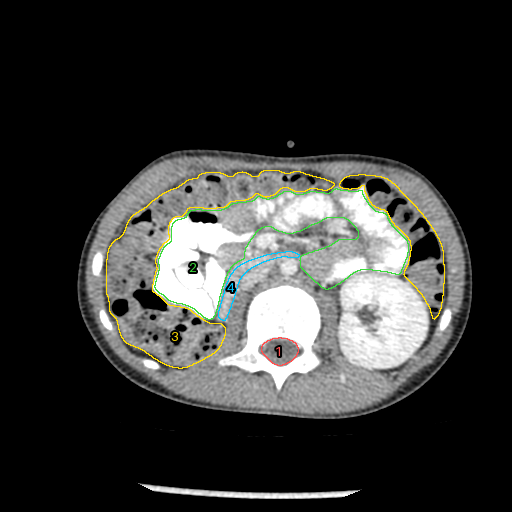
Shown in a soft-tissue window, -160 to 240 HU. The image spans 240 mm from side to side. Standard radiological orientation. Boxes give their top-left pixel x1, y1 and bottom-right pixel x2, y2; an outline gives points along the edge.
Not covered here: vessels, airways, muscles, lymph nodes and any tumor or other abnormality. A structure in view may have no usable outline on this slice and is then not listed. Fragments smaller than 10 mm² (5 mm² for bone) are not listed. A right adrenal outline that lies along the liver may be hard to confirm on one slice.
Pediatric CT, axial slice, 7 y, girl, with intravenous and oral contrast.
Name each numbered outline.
1: spinal canal
2: small intestine
3: large intestine
4: duodenum
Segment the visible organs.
- Large intestine: outline [263, 170, 300, 171, 329, 180, 334, 185, 327, 190, 310, 188, 305, 191, 283, 187, 273, 195, 265, 197, 256, 193, 245, 200, 231, 201, 224, 207, 190, 207, 182, 216, 171, 220, 169, 239, 155, 259, 157, 269, 152, 290, 170, 305, 188, 308, 210, 323, 221, 323, 225, 327, 225, 335, 219, 348, 192, 365, 178, 368, 126, 343, 109, 311, 106, 259, 109, 246, 123, 233, 130, 217, 162, 193, 201, 173, 220, 172, 232, 176, 242, 171, 257, 176]; outline [358, 174, 381, 176, 394, 183, 423, 214, 439, 238, 443, 250, 444, 283, 441, 308, 434, 319, 422, 295, 403, 274, 411, 249, 408, 238, 394, 225, 386, 211, 371, 204, 363, 185, 351, 189, 339, 186, 344, 177]
- Small intestine: outline [335, 188, 362, 190, 368, 203, 376, 211, 385, 213, 407, 240, 407, 257, 399, 274, 361, 269, 331, 288, 321, 287, 300, 267, 300, 256, 338, 239, 355, 239, 358, 236, 358, 231, 347, 219, 327, 217, 293, 233, 270, 226, 259, 229, 245, 248, 244, 258, 227, 273, 211, 319, 187, 305, 168, 300, 155, 289, 158, 258, 171, 240, 172, 223, 185, 217, 190, 210, 220, 210, 232, 203, 251, 201, 257, 196, 272, 198, 283, 191, 328, 193]
- Duodenum: outline [285, 251, 295, 252, 299, 254, 299, 256, 277, 257, 264, 261, 249, 269, 239, 280, 227, 317, 225, 320, 220, 319, 218, 317, 218, 310, 226, 283, 233, 270, 237, 266, 248, 260, 266, 254]
- Spinal canal: outline [278, 337, 292, 340, 296, 343, 298, 347, 298, 352, 296, 356, 291, 361, 282, 365, 272, 363, 261, 351, 261, 346, 264, 342, 272, 338]
- Left kidney: outline [369, 272, 404, 281, 418, 295, 427, 311, 425, 337, 412, 355, 396, 367, 369, 368, 354, 364, 340, 346, 341, 288, 350, 278]
- Skeleton: x1=92 y1=252 x2=102 y2=275; x1=100 y1=310 x2=112 y2=329; x1=144 y1=360 x2=158 y2=369; outline [282, 285, 298, 287, 311, 296, 317, 306, 320, 321, 311, 346, 318, 363, 304, 373, 292, 372, 278, 389, 269, 372, 250, 371, 234, 364, 222, 365, 220, 360, 237, 354, 245, 347, 248, 313, 254, 298, 261, 292] with a hole [273, 337, 289, 338, 301, 346, 304, 352, 287, 365, 277, 366, 257, 350, 260, 344]; x1=440 y1=310 x2=450 y2=329
- Outer skin contour: outline [184, 149, 268, 155, 364, 154, 401, 162, 423, 175, 455, 215, 471, 264, 468, 318, 446, 361, 419, 388, 387, 407, 356, 417, 323, 420, 197, 407, 160, 396, 124, 376, 102, 353, 82, 317, 78, 302, 78, 268, 82, 249, 99, 214, 131, 178, 155, 159]